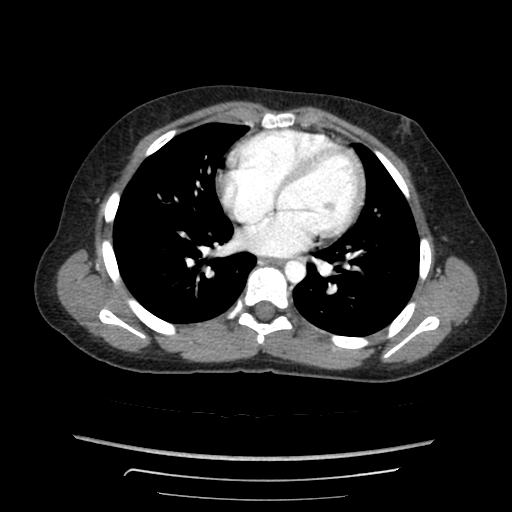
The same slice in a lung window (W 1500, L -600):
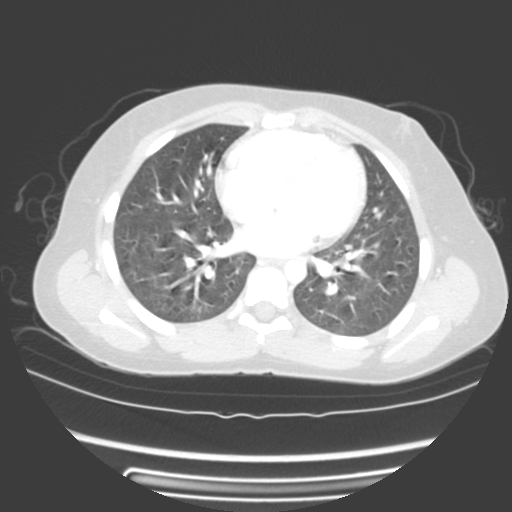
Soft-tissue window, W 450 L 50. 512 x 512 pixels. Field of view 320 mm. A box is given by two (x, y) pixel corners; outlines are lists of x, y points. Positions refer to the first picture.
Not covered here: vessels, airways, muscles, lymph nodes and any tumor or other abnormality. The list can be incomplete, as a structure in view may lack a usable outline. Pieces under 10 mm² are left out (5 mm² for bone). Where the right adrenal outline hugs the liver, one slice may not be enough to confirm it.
Axial CT image, female, 10 years old, with intravenous and oral contrast.
On this slice:
[{"structure": "right lung", "location": ["outline (207, 124) (244, 129) (217, 162) (213, 166) (208, 164) (205, 169) (221, 211) (231, 225) (231, 232) (225, 240) (202, 243) (186, 231) (176, 229) (176, 234) (189, 246) (182, 256) (185, 274) (193, 276) (197, 284) (202, 276) (208, 280) (215, 278) (215, 266) (220, 259) (249, 254) (255, 260) (243, 287) (224, 310) (196, 321) (170, 321) (143, 305) (124, 280) (114, 243) (116, 215) (126, 188) (142, 164) (173, 139) with a hole (196, 178) (204, 187) (197, 197) (193, 195)"], "area": "about 66.0 cm² on this slice"},
{"structure": "right breast", "location": ["outline (163, 96) (175, 97) (178, 101) (176, 107) (139, 129) (128, 132) (120, 132) (115, 128) (115, 124) (129, 112) (146, 102)"], "area": "about 4.6 cm² on this slice"},
{"structure": "heart", "location": ["outline (265, 128) (317, 132) (344, 143) (358, 157) (364, 176) (361, 207) (348, 228) (328, 245) (296, 256) (269, 256) (249, 249) (235, 231) (217, 194) (218, 169) (229, 148) (239, 138)"], "area": "about 59.8 cm² on this slice"},
{"structure": "spinal canal", "location": ["outline (260, 302) (269, 302) (274, 307) (274, 314) (271, 319) (264, 321) (257, 317) (255, 313) (255, 307)"]},
{"structure": "esophagus", "location": ["(265, 257)-(281, 264)"]},
{"structure": "left lung", "location": ["outline (362, 147) (379, 161) (407, 204) (418, 240) (417, 277) (408, 299) (388, 323) (365, 335) (346, 335) (307, 319) (296, 306) (294, 290) (311, 269) (325, 281) (323, 290) (328, 296) (338, 291) (338, 281) (344, 272) (363, 273) (358, 262) (369, 250) (355, 248) (351, 244) (341, 249) (337, 247) (353, 228) (366, 204) (366, 170) (358, 152)"], "area": "about 44.0 cm² on this slice"},
{"structure": "left breast", "location": ["outline (365, 104) (399, 114) (415, 122) (434, 146) (438, 156) (436, 164) (432, 168) (418, 165) (372, 130) (361, 116) (361, 109)"], "area": "about 9.4 cm² on this slice"},
{"structure": "skeleton", "location": ["outline (103, 309) (109, 310) (124, 323) (143, 334) (144, 337) (142, 338) (119, 325) (104, 323) (99, 318) (99, 313)", "outline (105, 241) (108, 242) (111, 246) (115, 257) (118, 270) (118, 278) (115, 281) (110, 277) (107, 272) (103, 260) (101, 249)", "outline (114, 193) (118, 195) (119, 200) (113, 218) (107, 221) (104, 215) (104, 209) (108, 200)", "outline (130, 300) (135, 301) (157, 318) (170, 324) (173, 327) (174, 332) (172, 334) (164, 334) (149, 327) (133, 311) (129, 304)", "(146, 131)-(174, 154)", "(229, 301)-(241, 317)", "outline (243, 313) (249, 314) (259, 324) (271, 324) (280, 316) (283, 316) (290, 323) (291, 327) (289, 329) (278, 329) (267, 333) (263, 336) (263, 341) (259, 343) (257, 340) (258, 333) (254, 329) (239, 322) (239, 319)", "outline (265, 267) (277, 270) (283, 277) (286, 284) (287, 305) (285, 307) (279, 307) (271, 301) (265, 299) (260, 300) (252, 305) (248, 305) (246, 303) (245, 298) (248, 290) (248, 281) (250, 276) (257, 269)", "outline (285, 113) (294, 114) (298, 119) (286, 127) (266, 127) (262, 124) (262, 120) (265, 116)", "outline (334, 336) (362, 338) (367, 343) (360, 348) (341, 348) (334, 343) (332, 339)", "outline (376, 152) (382, 154) (399, 172) (407, 186) (407, 196) (399, 187) (385, 165) (376, 154)", "outline (428, 316) (435, 316) (439, 320) (439, 323) (435, 329) (422, 331) (416, 334) (394, 352) (387, 357) (384, 357) (384, 355) (387, 352) (405, 339)", "outline (411, 303) (414, 304) (414, 309) (410, 318) (397, 333) (390, 337) (389, 328) (392, 322)", "outline (422, 240) (427, 241) (431, 254) (430, 266) (424, 278) (420, 275) (420, 246)"]},
{"structure": "outer skin contour", "location": ["outline (209, 85) (330, 94) (359, 100) (415, 122) (453, 172) (497, 252) (508, 299) (501, 319) (491, 333) (468, 351) (430, 371) (396, 381) (367, 383) (279, 373) (156, 374) (129, 371) (91, 357) (55, 329) (38, 308) (34, 280) (40, 258) (56, 231) (70, 184) (82, 162) (108, 130) (134, 108) (167, 94)"]}]